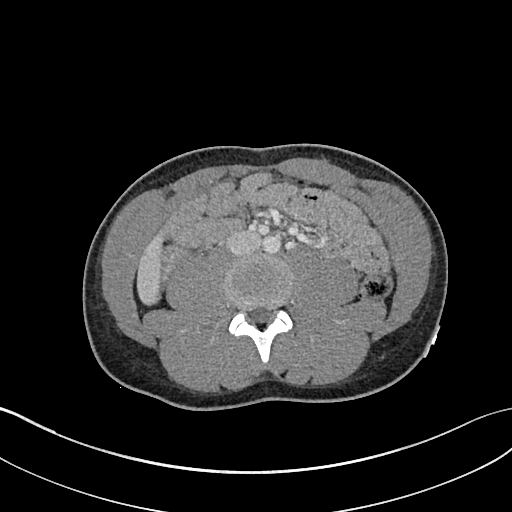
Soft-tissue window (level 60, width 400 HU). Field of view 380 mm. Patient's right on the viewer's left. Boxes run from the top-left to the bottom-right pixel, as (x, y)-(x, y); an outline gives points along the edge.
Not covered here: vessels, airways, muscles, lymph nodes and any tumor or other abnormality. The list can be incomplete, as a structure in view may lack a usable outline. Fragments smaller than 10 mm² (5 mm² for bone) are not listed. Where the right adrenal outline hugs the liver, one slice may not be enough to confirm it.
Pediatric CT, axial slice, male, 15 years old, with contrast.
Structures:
Liver at outline (158, 234) (162, 238) (158, 274) (159, 301) (147, 305) (141, 300) (138, 294) (138, 267) (146, 248) (153, 238). Small bowel: outline (257, 172) (270, 173) (273, 183) (325, 188) (357, 205) (383, 238) (392, 271) (374, 269) (363, 273) (341, 259) (323, 255) (323, 238) (315, 227) (274, 207) (256, 211) (245, 226) (207, 245) (191, 247) (164, 240) (162, 227) (183, 202) (216, 184). Large bowel: outline (167, 244) (185, 247) (190, 249) (191, 251) (174, 267) (167, 282) (166, 288) (162, 292) (160, 288) (161, 255) (163, 247); outline (276, 174) (281, 174) (291, 178) (304, 180) (309, 182) (309, 185) (302, 186) (287, 181) (274, 181) (273, 178); outline (373, 271) (382, 271) (388, 273) (393, 278) (393, 287) (390, 293) (383, 299) (373, 301) (361, 301) (357, 297) (358, 288) (364, 277). Bone: outline (280, 311) (285, 312) (288, 315) (291, 320) (292, 326) (287, 331) (277, 333) (273, 337) (270, 344) (269, 356) (266, 362) (262, 360) (257, 346) (251, 337) (245, 334) (236, 336) (229, 330) (229, 326) (233, 318) (239, 313) (241, 313) (244, 315) (244, 320) (249, 325) (253, 326) (260, 332) (263, 332) (274, 321). Body surface (skin) at outline (288, 144) (333, 146) (370, 158) (400, 176) (427, 203) (441, 229) (447, 254) (445, 300) (437, 334) (429, 350) (407, 374) (388, 387) (343, 401) (260, 401) (203, 411) (171, 405) (117, 382) (101, 367) (92, 351) (82, 302) (88, 252) (111, 207) (143, 174) (180, 154) (213, 146) (266, 148).